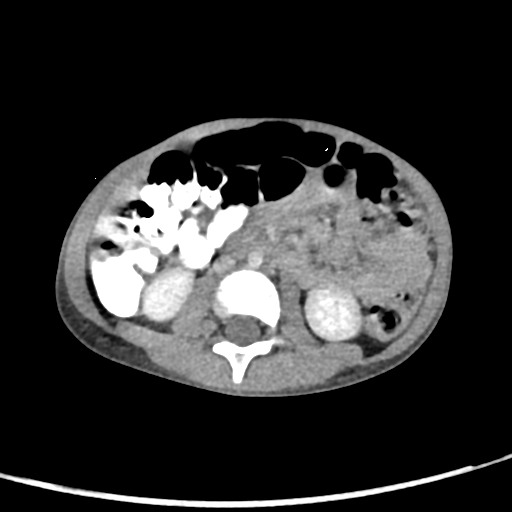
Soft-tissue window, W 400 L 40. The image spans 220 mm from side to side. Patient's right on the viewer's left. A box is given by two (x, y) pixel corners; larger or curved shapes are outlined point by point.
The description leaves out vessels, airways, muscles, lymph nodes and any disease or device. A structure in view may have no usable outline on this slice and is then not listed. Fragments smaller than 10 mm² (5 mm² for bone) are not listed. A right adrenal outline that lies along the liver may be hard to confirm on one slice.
Axial CT, female, 3 years old, with contrast.
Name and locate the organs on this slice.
- Liver: (90, 250)-(100, 267); outline (142, 166) (144, 166) (144, 169) (134, 189) (127, 196) (120, 200) (113, 208) (108, 228) (99, 236) (93, 238) (92, 235) (96, 221) (113, 191) (127, 177); 2.1 cm²
- Duodenum: (230, 240)-(272, 258)
- Small intestine: outline (172, 148) (186, 150) (216, 169) (236, 165) (254, 167) (280, 157) (292, 158) (308, 169) (327, 164) (341, 166) (351, 178) (355, 217) (365, 229) (404, 230) (427, 241) (426, 251) (432, 263) (428, 279) (414, 278) (372, 302) (337, 282) (320, 282) (303, 289) (290, 272) (279, 268) (274, 261) (273, 249) (278, 236) (276, 227) (271, 224) (267, 224) (255, 237) (215, 252) (210, 264) (200, 270) (185, 266) (166, 269) (167, 262) (177, 250) (162, 237) (152, 236) (141, 243) (130, 238) (104, 237) (115, 208) (137, 188) (150, 161) (160, 152); 49.8 cm²
- Large intestine: outline (151, 238) (163, 240) (171, 246) (171, 251) (158, 259) (154, 270) (145, 281) (136, 312) (130, 316) (119, 316) (110, 312) (100, 300) (92, 277) (93, 269) (102, 255) (99, 244) (104, 240) (120, 242) (130, 240) (142, 244); outline (269, 119) (288, 120) (307, 129) (329, 133) (339, 141) (352, 140) (368, 150) (385, 154) (418, 195) (430, 235) (424, 237) (402, 228) (371, 229) (364, 226) (356, 215) (357, 200) (352, 176) (338, 163) (329, 162) (309, 168) (293, 157) (282, 155) (256, 165) (215, 167) (192, 154) (192, 145) (199, 138); outline (413, 280) (422, 282) (424, 291) (415, 313) (405, 327) (398, 334) (387, 340) (376, 339) (367, 333) (364, 328) (364, 321) (369, 308) (374, 303) (390, 296); 30.1 cm²
- Right kidney: (143, 268)-(194, 321); 3.6 cm²
- Left kidney: outline (319, 284) (343, 286) (357, 300) (361, 321) (359, 330) (353, 336) (341, 340) (328, 340) (315, 333) (310, 326) (305, 311) (306, 299) (309, 292); 4.8 cm²
- Bones: outline (272, 339) (274, 339) (275, 341) (271, 345) (269, 351) (264, 354) (257, 354) (251, 358) (244, 370) (241, 380) (238, 383) (236, 383) (233, 380) (233, 370) (228, 359) (225, 356) (216, 353) (213, 350) (214, 345) (222, 341) (227, 341) (237, 346) (245, 347) (255, 342) (267, 341); (217, 271)-(279, 327)
- Skin surface: outline (247, 115) (330, 120) (406, 161) (429, 181) (439, 196) (452, 241) (447, 298) (427, 338) (391, 369) (351, 385) (316, 393) (279, 397) (229, 395) (178, 383) (108, 359) (83, 344) (65, 324) (55, 293) (58, 259) (70, 222) (94, 186) (122, 161) (186, 128)